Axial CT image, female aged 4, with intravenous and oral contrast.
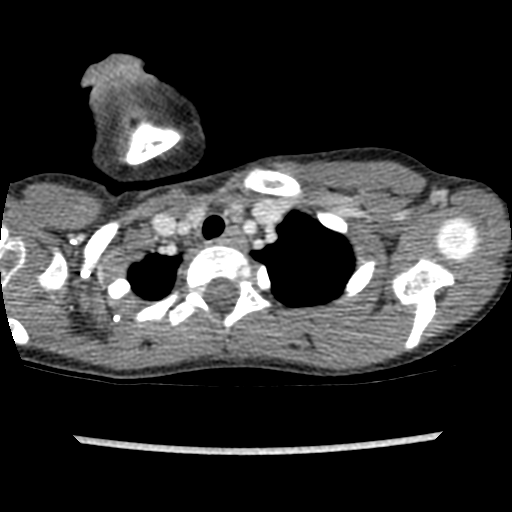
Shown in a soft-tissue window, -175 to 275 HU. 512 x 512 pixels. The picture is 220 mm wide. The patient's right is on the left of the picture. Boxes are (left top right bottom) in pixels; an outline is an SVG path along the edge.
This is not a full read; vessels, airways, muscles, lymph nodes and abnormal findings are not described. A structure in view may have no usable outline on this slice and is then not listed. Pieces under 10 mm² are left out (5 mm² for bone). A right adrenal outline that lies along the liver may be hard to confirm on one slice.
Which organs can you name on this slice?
Right lung, vertebral canal, esophagus and left lung.
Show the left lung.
Outline M294 211L340 235L351 251L353 266L341 291L321 303L294 305L279 299L273 291L266 266L254 256L278 239V227Z.
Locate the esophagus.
At (222 227 245 246).
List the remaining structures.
- Right lung: (129 255 177 298)
- Vertebral canal: (203 277 239 310)
- Bone: (0 232 25 286); (9 318 28 343); (38 252 67 289); outline M110 223L117 224L116 232L97 260L94 263L87 265L84 254L86 245L91 237L99 229Z; (108 278 129 299); (126 123 179 164); (136 294 177 321); outline M213 246H224L241 253L249 268V275L245 277L239 274L233 279L225 276L213 277L207 283V289L201 296L208 308L207 310L196 306L185 319L173 325L169 320V313L184 302L190 292L187 282V271L190 264L202 250Z; outline M243 280L251 282L252 288L264 300L267 301L269 305L261 309L248 312L231 325L226 326L224 321L226 317L233 311L236 305L238 298L240 296L239 283Z; (245 170 300 196); (256 266 269 288); (318 213 347 232); outline M370 261L374 262V265L372 275L369 281L354 295H348V291L346 288L350 279L364 263Z; outline M421 259L429 260L449 272L453 276V283L443 285L434 292L435 313L422 331L418 342L412 347H406L405 344L411 333L416 315V305L414 303H402L394 291L393 281Z; (437 219 477 259)
- Body surface (skin): outline M116 54L128 55L142 62L193 105L203 129V161L211 170H222L272 155L378 147L401 152L440 172L485 185L510 210V287L475 325L439 350L407 365L363 375L323 378L264 369L224 368L156 378L115 379L55 369L28 359L19 349L1 306L0 229L4 211L1 206L12 188L28 177L44 173L80 174L90 168L93 117L86 91V76L98 61Z